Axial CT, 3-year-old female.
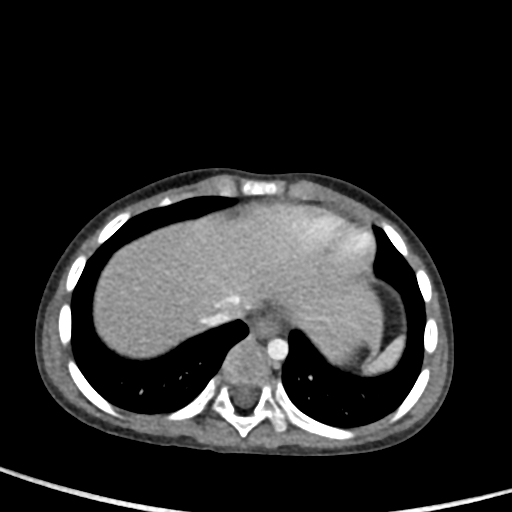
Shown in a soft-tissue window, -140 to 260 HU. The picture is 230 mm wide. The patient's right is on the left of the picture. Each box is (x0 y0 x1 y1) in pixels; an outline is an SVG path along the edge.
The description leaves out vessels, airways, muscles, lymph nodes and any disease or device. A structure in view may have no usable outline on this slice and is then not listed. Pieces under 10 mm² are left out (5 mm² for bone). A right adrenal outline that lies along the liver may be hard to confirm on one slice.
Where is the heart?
Outline M264 199L318 204L360 221L373 233L375 251L370 265L355 279L326 277L244 218L240 212L244 206Z.
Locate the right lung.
Outline M193 198H222L226 202L200 215L175 219L128 239L116 247L99 268L89 302V320L95 339L112 356L132 364H145L162 360L189 340L236 321L242 322L247 332L227 348L215 372L186 403L174 409L136 411L107 399L82 372L72 344L74 291L88 261L127 222L145 212Z.
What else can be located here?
Liver: outline M220 213L242 219L328 280L367 278L383 313V328L374 356L362 364L369 351L362 343L337 365L333 364L292 317L270 303L190 335L155 356L133 357L110 347L95 328L93 302L98 280L113 255L130 242L156 230Z
Spinal canal: outline M238 384H249L257 389V401L252 407L240 408L232 402L231 391Z
Esophagus: outline M266 309H272L279 313L283 322L284 332L275 337L262 339L257 337L252 331L251 319L253 315L258 311Z
Left lung: outline M377 230L387 237L411 269L423 301L425 321L421 363L410 389L393 409L364 423L334 425L309 415L297 406L284 386L282 372L290 354V336L295 332L309 343L326 365L349 378L375 380L392 373L400 365L408 347V311L401 292L376 271Z
Stomach: (341 346 365 370)
Spleen: outline M401 333L405 335V342L402 352L395 365L390 370L383 373L374 375H363V368L370 363Z
Skeleton: (59 307 71 341); (67 258 84 288); outline M70 364H73L78 369L89 385L108 404L110 411H106L97 406L80 390L70 372Z; (99 214 127 240); outline M210 383L213 384V393L197 413L182 419H174L172 417L175 413L195 400Z; outline M265 388L269 389L275 406L282 413L283 426L281 428L277 427L270 418L264 417L244 435H242L236 427L215 408V403L218 396L222 390H225L233 408V412L237 416L250 417L254 413L262 392Z; (244 184 275 193); outline M280 386L291 403L303 414L319 423L347 432L349 435L344 438L327 437L308 431L294 423L285 413L276 397V391Z; (385 226 406 253); outline M424 371L428 373V379L421 394L407 411L398 416L397 414L401 405L410 393L421 373Z; (417 271 431 299); (424 321 437 351)
Outer skin contour: outline M205 168L262 173L301 172L334 177L374 196L413 232L439 275L453 331V368L447 392L435 414L417 432L395 445L353 458L303 459L218 453L137 444L84 423L55 400L38 368L35 327L44 289L60 257L76 235L117 200L163 178Z